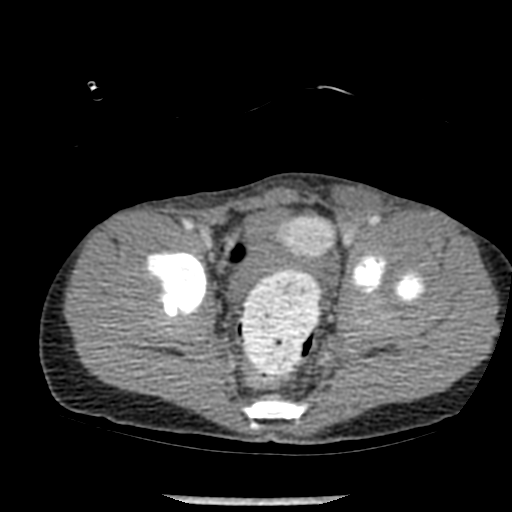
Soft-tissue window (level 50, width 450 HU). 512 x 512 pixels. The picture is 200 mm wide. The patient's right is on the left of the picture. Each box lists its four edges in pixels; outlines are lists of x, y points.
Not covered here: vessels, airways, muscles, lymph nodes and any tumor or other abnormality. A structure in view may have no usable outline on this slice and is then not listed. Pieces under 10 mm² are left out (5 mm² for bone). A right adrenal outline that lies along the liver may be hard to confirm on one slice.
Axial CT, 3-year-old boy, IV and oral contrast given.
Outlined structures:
[{"structure": "large intestine", "location": ["outline (231, 233) (240, 234) (247, 239) (249, 243) (249, 254) (241, 264) (229, 268) (225, 275) (218, 276) (215, 273) (215, 265) (218, 258) (218, 246) (222, 239)", "outline (288, 267) (303, 270) (320, 283) (323, 290) (322, 318) (306, 363) (283, 377) (267, 379) (245, 359) (238, 346) (234, 325) (251, 286) (266, 273)", "outline (295, 215) (317, 215) (329, 218) (336, 229) (335, 245) (328, 252) (316, 258) (298, 257) (289, 253) (279, 243) (277, 230) (287, 218)"]},
{"structure": "urinary bladder", "location": ["outline (261, 241) (268, 242) (283, 254) (297, 260) (310, 263) (327, 262) (338, 264) (340, 273) (337, 284) (335, 286) (330, 286) (314, 272) (303, 267) (291, 264) (283, 265) (261, 272) (249, 285) (239, 300) (234, 303) (231, 299) (232, 287) (256, 244)"]},
{"structure": "rectum", "location": ["left=242, top=359, right=282, bottom=391"]},
{"structure": "left femoral head", "location": ["outline (409, 270) (416, 271) (423, 276) (425, 281) (425, 291) (418, 298) (408, 303) (405, 303) (396, 297) (394, 293) (394, 287) (399, 278)"]},
{"structure": "other bones", "location": ["outline (164, 253) (190, 254) (203, 268) (206, 282) (205, 292) (200, 303) (189, 313) (185, 314) (178, 310) (174, 316) (169, 316) (164, 311) (164, 304) (161, 300) (161, 296) (164, 293) (162, 281) (148, 269) (149, 256)", "outline (268, 400) (287, 402) (295, 404) (297, 406) (304, 405) (305, 408) (297, 418) (250, 417) (244, 410) (244, 408) (250, 407) (256, 402)", "outline (367, 256) (374, 257) (377, 262) (380, 258) (384, 262) (379, 283) (369, 292) (365, 291) (366, 287) (364, 285) (356, 284) (354, 279) (355, 268)"]},
{"structure": "skin surface", "location": ["outline (294, 172) (345, 178) (426, 204) (474, 230) (510, 257) (506, 303) (510, 303) (510, 307) (477, 383) (456, 411) (431, 425) (394, 435) (297, 447) (239, 443) (139, 429) (76, 413) (57, 400) (48, 386) (40, 361) (40, 318) (56, 273) (89, 231) (112, 214) (136, 204) (230, 188)"]}]